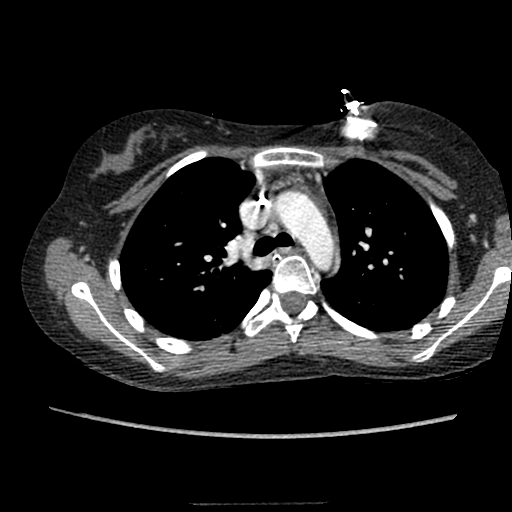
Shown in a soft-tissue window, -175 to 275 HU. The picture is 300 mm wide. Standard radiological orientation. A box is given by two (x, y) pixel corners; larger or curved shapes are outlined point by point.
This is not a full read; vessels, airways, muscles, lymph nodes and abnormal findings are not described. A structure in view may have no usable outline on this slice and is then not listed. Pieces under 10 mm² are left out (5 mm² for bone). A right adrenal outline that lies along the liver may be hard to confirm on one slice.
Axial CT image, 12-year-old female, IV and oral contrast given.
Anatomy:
Right breast at outline (162, 109) (214, 117) (223, 122) (223, 129) (213, 141) (166, 157) (109, 203) (90, 206) (64, 198) (62, 192) (70, 166) (79, 149) (95, 132) (129, 114). Right lung: outline (207, 158) (230, 160) (254, 179) (237, 206) (237, 232) (224, 244) (217, 245) (224, 250) (224, 255) (207, 271) (211, 273) (217, 269) (221, 272) (238, 264) (250, 272) (269, 271) (271, 277) (232, 329) (208, 339) (192, 339) (184, 333) (174, 335) (159, 329) (134, 306) (122, 282) (120, 258) (136, 220) (165, 182) (182, 168) with a hole (219, 217) (228, 225) (226, 228) (217, 224) with a hole (205, 253) (210, 253) (214, 259) (205, 262) (202, 257) with a hole (200, 283) (206, 289) (193, 292) (191, 289). Esophagus: (269, 250)-(287, 265). Spinal canal: (281, 292)-(305, 314). The left lung is at outline (351, 160) (373, 162) (404, 182) (427, 207) (445, 242) (447, 277) (443, 295) (423, 317) (403, 329) (372, 329) (349, 319) (332, 305) (322, 288) (322, 281) (333, 278) (342, 266) (340, 229) (324, 181) with a hole (364, 223) (373, 229) (368, 239) (363, 233) with a hole (360, 239) (370, 244) (367, 252) (357, 245). Left breast at outline (386, 102) (421, 108) (459, 129) (496, 172) (501, 186) (501, 201) (490, 203) (474, 196) (438, 166) (415, 153) (382, 146) (340, 145) (325, 139) (324, 132) (346, 114). Bones: outline (78, 282) (84, 282) (87, 285) (92, 299) (107, 322) (118, 333) (137, 348) (139, 348) (150, 359) (161, 365) (163, 367) (162, 370) (160, 371) (154, 369) (139, 352) (129, 348) (129, 345) (125, 344) (104, 324) (96, 310) (89, 302) (80, 299) (72, 293) (71, 287); (109, 261)-(120, 289); (124, 309)-(143, 331); (157, 337)-(189, 354); outline (200, 151) (205, 153) (203, 157) (187, 163) (169, 175) (167, 174) (169, 170) (179, 161) (190, 154); outline (264, 290) (267, 290) (271, 296) (274, 293) (277, 295) (280, 306) (282, 310) (287, 314) (290, 322) (288, 323) (281, 319) (274, 318) (252, 336) (249, 336) (245, 332) (244, 321) (247, 314) (255, 305) (260, 297) (260, 294) with a hole (270, 297) (273, 300) (271, 305) (252, 320) (250, 318) (268, 302); (254, 148)-(323, 166); (273, 256)-(316, 293); (286, 324)-(301, 341); (299, 301)-(317, 319); outline (324, 304) (347, 320) (368, 330) (373, 334) (374, 337) (366, 338) (351, 333) (340, 325) (328, 313); (412, 323)-(431, 339); outline (502, 266) (508, 267) (510, 269) (509, 279) (507, 281) (499, 283) (491, 291) (484, 303) (469, 319) (441, 339) (429, 357) (421, 361) (417, 360) (424, 358) (424, 355) (414, 358) (414, 356) (431, 347) (441, 336) (462, 320) (483, 299) (491, 287) (494, 272) (497, 268); outline (432, 206) (437, 208) (444, 214) (451, 226) (451, 230) (453, 233) (453, 243) (450, 246) (432, 211); (439, 297)-(454, 317). The skin surface is at outline (343, 87) (366, 104) (402, 102) (450, 120) (477, 145) (495, 171) (510, 211) (510, 302) (503, 314) (495, 344) (482, 363) (458, 373) (408, 383) (332, 376) (198, 391) (153, 391) (128, 385) (87, 367) (38, 326) (22, 292) (20, 276) (24, 255) (40, 219) (60, 191) (74, 155) (97, 130) (123, 116) (160, 108) (197, 112) (245, 124) (320, 124) (346, 112) (340, 92).